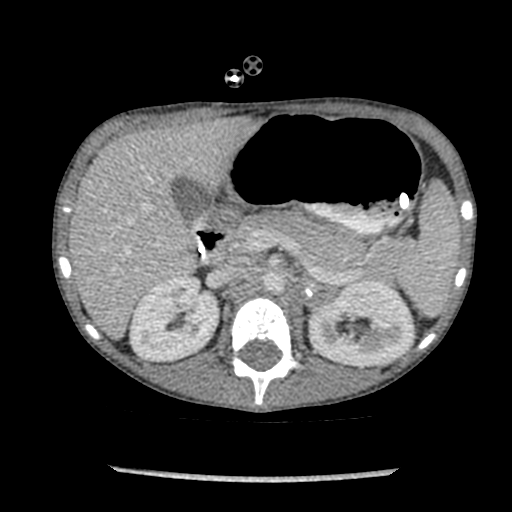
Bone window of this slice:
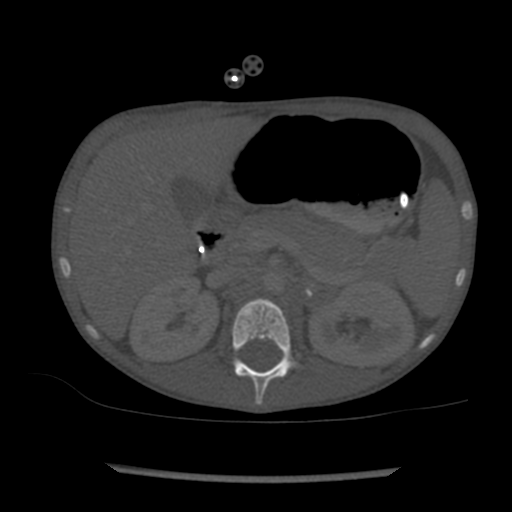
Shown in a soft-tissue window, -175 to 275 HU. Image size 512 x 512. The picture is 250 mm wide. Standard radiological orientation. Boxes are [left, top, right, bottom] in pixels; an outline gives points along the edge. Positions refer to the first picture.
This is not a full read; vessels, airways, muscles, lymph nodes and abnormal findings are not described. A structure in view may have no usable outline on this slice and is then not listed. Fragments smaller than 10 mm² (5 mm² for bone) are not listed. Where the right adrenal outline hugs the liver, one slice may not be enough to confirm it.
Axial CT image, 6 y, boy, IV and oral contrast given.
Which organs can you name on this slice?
Vertebral canal, liver, gallbladder, spleen, stomach, pancreas, duodenum, right kidney and left kidney.
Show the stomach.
Outline 284,111 374,116 404,129 419,146 424,161 423,182 412,215 375,237 358,235 293,206 251,206 230,225 215,224 210,212 224,195 228,169 236,151 262,120.
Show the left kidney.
Outline 366,282 384,284 403,299 413,329 412,342 401,355 381,364 354,365 331,359 319,352 310,340 311,313 316,306 334,302 348,287.
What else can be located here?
Vertebral canal: [241, 339, 279, 371]
Liver: outline 254,116 259,119 232,151 218,185 210,187 182,172 175,172 169,177 171,203 191,237 191,267 185,273 165,277 145,288 131,308 122,336 118,339 109,337 88,313 70,263 70,228 83,175 101,150 124,136
Gallbladder: [171, 177, 211, 220]
Spleen: outline 434,176 443,181 455,202 461,223 461,243 447,305 440,316 429,318 421,314 411,302 398,279 398,271 420,240 420,204
Pancreas: outline 268,210 306,218 334,234 361,244 396,236 411,237 414,241 395,270 399,286 377,279 363,280 363,271 330,269 279,231 256,227 236,233 244,218
Duodenum: [192, 220, 229, 267]
Right kidney: outline 181,277 198,279 199,291 213,297 218,311 216,327 209,340 189,355 168,361 144,359 135,353 131,345 131,326 136,307 149,291
Bone: [59, 257, 70, 277]; [64, 208, 70, 212]; [86, 325, 97, 337]; outline 257,298 268,299 282,311 289,331 290,359 296,364 283,377 275,377 268,382 260,404 255,403 256,392 253,380 246,375 237,375 234,371 234,361 238,359 252,369 264,372 272,368 284,354 274,341 267,337 249,339 238,349 232,345 232,327 237,312 244,304; [419, 334, 434, 348]; [455, 268, 465, 286]; [461, 201, 472, 219]
Body surface (skin): outline 312,98 359,98 405,108 438,128 457,151 475,200 477,225 469,284 443,338 412,369 372,393 330,405 269,413 235,411 183,401 148,387 107,361 82,336 72,320 52,264 52,218 56,195 82,141 105,120 146,106 200,100 286,103